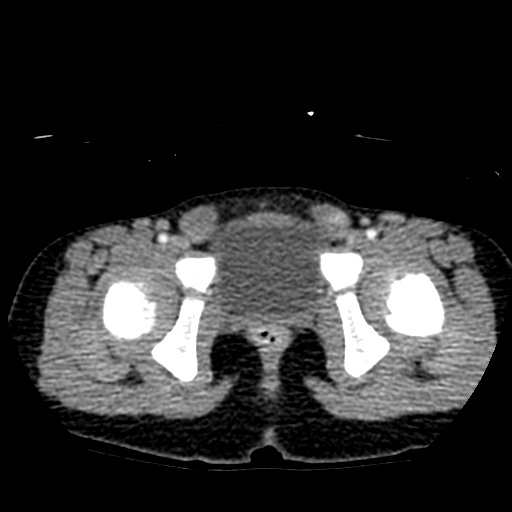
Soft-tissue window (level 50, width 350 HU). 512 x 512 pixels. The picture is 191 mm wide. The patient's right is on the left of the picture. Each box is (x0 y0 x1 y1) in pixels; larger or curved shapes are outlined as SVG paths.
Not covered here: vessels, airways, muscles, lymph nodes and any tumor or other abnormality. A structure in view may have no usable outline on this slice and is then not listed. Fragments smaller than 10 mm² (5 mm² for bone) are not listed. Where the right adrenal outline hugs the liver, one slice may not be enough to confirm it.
CT, axial slice, male aged 2, IV and oral contrast given.
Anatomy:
Bladder: outline M257 226L294 227L317 236L319 296L307 310L291 315L238 314L218 304L216 282L220 245L233 234Z
Rectum: (246 322 295 374)
Gonads: (190 206 217 229); (311 203 337 221)
Head of the right femur: outline M126 279L146 283L152 289L157 301V316L154 326L145 336L134 340L115 338L107 331L102 320L104 300L108 287L113 282Z
Head of the left femur: outline M409 273L427 274L438 294L443 308L444 320L441 329L435 335L423 337L404 335L390 329L386 324L383 301L388 286L395 277Z
Remaining bones: outline M187 298L201 300L203 306L198 319L195 340L197 372L192 379L183 381L158 362L153 357L152 350L172 330L179 318L183 302Z; (176 257 215 291); (321 253 362 290); outline M348 292H351L355 296L365 322L389 344L387 352L358 377L348 373L344 367L345 338L342 318L336 303L339 296Z
Body surface (skin): outline M252 186L311 188L364 206L411 212L462 224L485 234L510 254L507 299L510 307L489 359L465 402L427 443L390 457L340 464H305L271 454L231 465L185 462L86 439L68 428L46 402L22 359L11 325L16 289L36 255L52 241L80 228L152 213L210 192Z